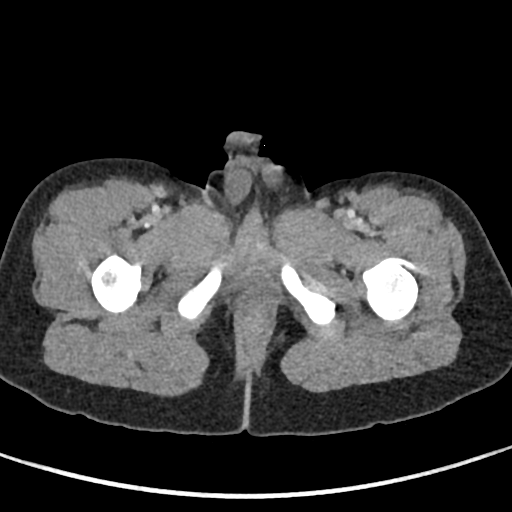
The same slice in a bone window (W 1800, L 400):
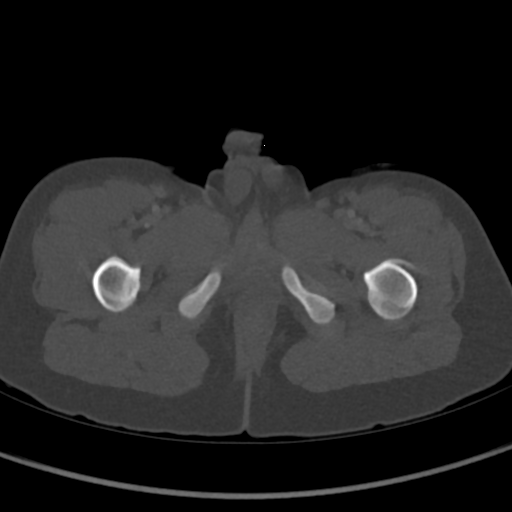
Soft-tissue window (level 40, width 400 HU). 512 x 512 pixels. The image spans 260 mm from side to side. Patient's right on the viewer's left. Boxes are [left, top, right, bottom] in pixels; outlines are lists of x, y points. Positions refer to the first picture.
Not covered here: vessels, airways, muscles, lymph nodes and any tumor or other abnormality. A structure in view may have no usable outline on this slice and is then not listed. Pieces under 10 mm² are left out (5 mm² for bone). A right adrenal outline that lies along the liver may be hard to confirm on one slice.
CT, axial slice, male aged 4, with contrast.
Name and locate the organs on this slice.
Right proximal femur at [91, 255, 140, 312]. Gonads (testes) at [224, 168, 251, 202]; [260, 167, 283, 192]. The left proximal femur is at outline 392,257 403,258 416,267 416,272 409,269 408,271 415,279 417,297 413,307 405,316 395,320 387,320 379,316 369,303 367,286 362,276 366,270. Other bones at outline 216,267 220,272 220,282 217,289 206,302 201,311 195,317 190,319 182,315 178,309 178,305 182,298 195,288; outline 286,264 295,271 304,287 311,292 315,292 324,296 334,304 334,315 328,323 316,323 308,315 299,300 288,290 281,275 282,268. Skin surface: outline 237,132 247,132 256,137 271,158 302,177 310,192 326,182 377,170 420,174 454,191 474,213 500,263 510,275 510,374 482,391 423,417 320,437 206,436 138,431 61,413 1,383 1,244 34,187 63,166 109,157 154,162 203,186 209,175 220,168 226,142.